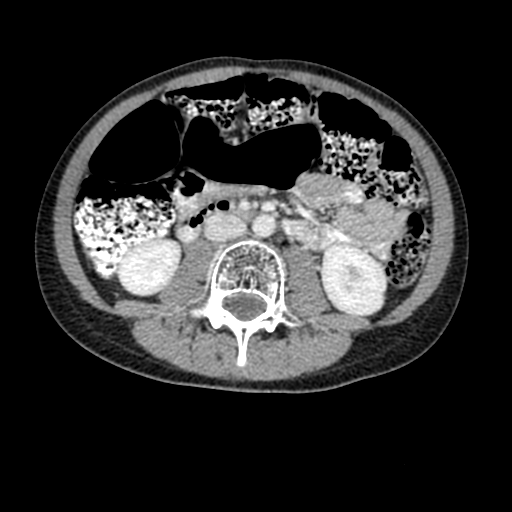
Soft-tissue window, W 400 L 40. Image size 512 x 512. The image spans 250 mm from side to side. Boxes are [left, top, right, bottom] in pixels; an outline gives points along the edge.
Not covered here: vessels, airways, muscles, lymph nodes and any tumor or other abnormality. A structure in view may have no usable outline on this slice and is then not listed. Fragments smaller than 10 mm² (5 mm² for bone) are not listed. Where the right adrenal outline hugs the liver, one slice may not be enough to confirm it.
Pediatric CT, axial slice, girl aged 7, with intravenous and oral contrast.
Anatomy:
[{"structure": "large intestine", "location": ["outline 244,74 282,77 344,94 371,108 405,138 423,170 432,210 427,257 413,285 395,287 386,272 391,246 404,227 402,210 392,203 366,197 350,181 309,169 288,189 239,182 211,183 176,210 165,235 138,243 125,252 118,260 113,276 104,277 90,264 76,237 73,210 90,156 104,136 130,111 164,92"]},
{"structure": "right kidney", "location": ["[120, 239, 178, 294]"]},
{"structure": "duodenum", "location": ["outline 222,195 237,196 256,203 257,215 252,219 242,219 228,213 216,212 205,221 199,237 195,241 190,243 181,241 175,232 175,222 180,213 202,200"]},
{"structure": "small intestine", "location": ["outline 308,172 348,182 363,199 401,211 402,220 384,263 354,241 339,240 315,250 284,231 279,219 282,204"]},
{"structure": "left kidney", "location": ["outline 338,244 350,244 360,248 384,272 387,284 383,299 375,310 367,313 352,312 340,309 331,302 324,284 320,263 326,250"]},
{"structure": "bones", "location": ["outline 242,242 261,242 280,259 284,273 284,305 292,316 301,320 301,324 295,327 279,322 270,332 265,327 258,328 247,339 246,361 238,365 239,347 235,332 224,323 215,328 207,316 192,318 190,312 207,304 211,296 211,277 221,254 with a hole 240,289 261,296 267,303 266,310 252,320 240,321 223,309 220,305 222,298"]},
{"structure": "skin surface", "location": ["outline 212,57 301,60 333,68 398,102 437,143 453,170 465,205 467,269 463,289 449,323 433,345 419,357 393,371 323,391 227,391 166,383 122,369 83,348 56,322 38,283 34,239 42,195 57,161 78,130 115,96 160,72"]}]